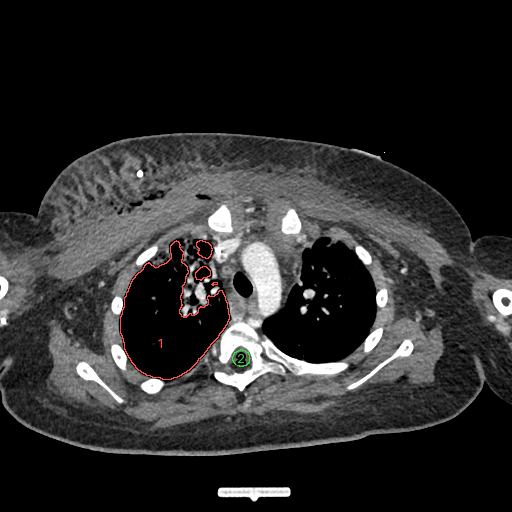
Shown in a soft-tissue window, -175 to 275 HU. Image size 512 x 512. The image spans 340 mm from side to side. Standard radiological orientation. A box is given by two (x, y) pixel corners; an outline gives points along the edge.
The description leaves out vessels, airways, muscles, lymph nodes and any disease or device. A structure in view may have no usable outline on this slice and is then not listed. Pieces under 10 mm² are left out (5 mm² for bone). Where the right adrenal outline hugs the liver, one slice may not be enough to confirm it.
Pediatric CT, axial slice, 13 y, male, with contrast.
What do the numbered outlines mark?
1: right lung
2: vertebral canal
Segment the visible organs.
The right lung is at outline (176, 240) (183, 251) (181, 261) (188, 270) (180, 296) (181, 315) (195, 314) (200, 306) (208, 303) (208, 295) (213, 296) (222, 290) (229, 319) (189, 370) (177, 377) (162, 379) (146, 375) (131, 362) (120, 333) (120, 316) (132, 279) (148, 262) (155, 267) (165, 263) (171, 257) (170, 245); (195, 266)-(210, 280); (196, 240)-(212, 258). The esophagus is at (229, 296)-(245, 318). Vertebral canal: (232, 349)-(250, 366). Left lung: outline (321, 238) (342, 243) (360, 260) (373, 281) (376, 309) (367, 335) (352, 352) (335, 361) (313, 363) (280, 350) (264, 333) (262, 325) (284, 306) (292, 288) (302, 284) (302, 254) with a hole (307, 288) (315, 292) (311, 300) (302, 295) with a hole (302, 304) (307, 305) (304, 314) (299, 310). Thymus at (264, 234)-(283, 251). Bone at (1, 276)-(8, 298); outline (80, 362) (85, 362) (105, 385) (122, 400) (120, 402) (116, 400) (102, 385) (96, 381) (92, 379) (84, 379) (76, 370) (76, 367); (111, 297)-(122, 313); (111, 344)-(126, 369); (136, 246)-(157, 264); (141, 379)-(162, 393); (208, 205)-(232, 232); outline (251, 319) (259, 321) (258, 325) (252, 327) (257, 336) (257, 339) (254, 340) (255, 343) (261, 345) (267, 339) (278, 350) (291, 358) (316, 365) (344, 363) (346, 367) (333, 374) (299, 374) (293, 363) (285, 359) (287, 366) (281, 361) (271, 358) (262, 346) (259, 354) (261, 362) (269, 364) (272, 371) (261, 373) (241, 390) (235, 385) (218, 380) (214, 375) (216, 372) (229, 376) (235, 373) (242, 374) (252, 368) (251, 354) (242, 345) (238, 345) (233, 350) (226, 362) (222, 362) (219, 358) (221, 355) (220, 343) (224, 333) (235, 323) (243, 322) (247, 324); (282, 209)-(300, 234); outline (407, 339) (413, 345) (413, 348) (409, 355) (399, 355) (395, 357) (383, 365) (375, 373) (359, 385) (351, 389) (348, 388) (351, 384) (360, 380) (381, 363) (390, 358) (404, 340); (356, 246)-(371, 263); outline (378, 328) (382, 329) (381, 337) (369, 351) (365, 351) (365, 341) (367, 337); (376, 289)-(387, 306); (493, 289)-(511, 315). The body surface (skin) is at outline (182, 132) (287, 138) (368, 152) (435, 189) (475, 235) (510, 237) (510, 402) (486, 390) (454, 417) (429, 427) (378, 433) (334, 443) (229, 455) (141, 455) (96, 451) (54, 439) (19, 422) (1, 405) (0, 400) (0, 213) (35, 210) (60, 173) (97, 148) (127, 138).